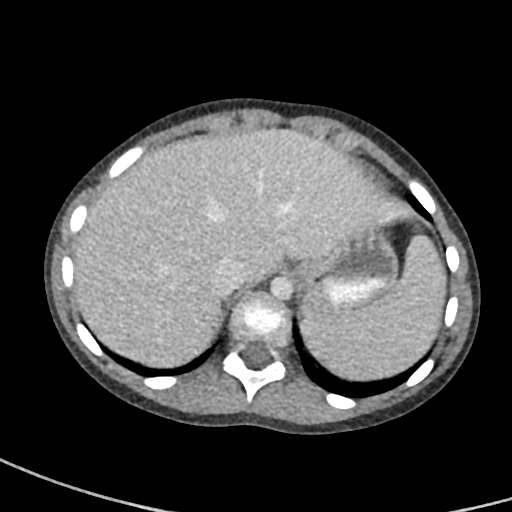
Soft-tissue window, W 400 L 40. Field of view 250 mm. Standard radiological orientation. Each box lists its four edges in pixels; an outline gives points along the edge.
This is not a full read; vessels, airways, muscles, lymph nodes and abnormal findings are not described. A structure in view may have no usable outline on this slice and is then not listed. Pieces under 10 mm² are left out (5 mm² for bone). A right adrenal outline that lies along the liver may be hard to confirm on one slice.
Axial CT, female aged 5, contrast given.
On this slice:
| Organ or tissue | Where |
|---|---|
| Spinal canal | left=244, top=340, right=269, bottom=364 |
| Left lung | outline (306, 361) (324, 376) (344, 386) (359, 387) (367, 386) (369, 384) (382, 384) (389, 380) (398, 378) (402, 375) (406, 376) (401, 382) (378, 393) (372, 393) (370, 395) (343, 395) (341, 393) (331, 391) (317, 383) (305, 369) (304, 363); left=411, top=198, right=425, bottom=215 |
| Heart | outline (357, 160) (364, 162) (378, 170) (387, 179) (388, 185) (386, 187) (380, 187) (369, 180) (357, 167) (355, 163) |
| Liver | outline (269, 129) (298, 132) (330, 147) (365, 179) (398, 201) (410, 216) (386, 223) (372, 221) (357, 225) (323, 251) (299, 258) (285, 257) (275, 270) (255, 279) (248, 278) (246, 268) (238, 259) (224, 260) (212, 276) (219, 300) (215, 329) (206, 345) (184, 363) (148, 365) (108, 346) (95, 333) (81, 310) (75, 277) (80, 235) (98, 198) (135, 165) (161, 150) |
| Spleen | outline (415, 226) (432, 242) (445, 276) (443, 308) (430, 345) (413, 363) (391, 375) (355, 380) (334, 373) (315, 358) (304, 341) (300, 331) (302, 313) (325, 316) (349, 312) (367, 306) (386, 293) (402, 277) |
| Stomach | outline (368, 224) (381, 226) (393, 248) (397, 263) (395, 281) (361, 306) (335, 313) (309, 313) (305, 306) (306, 286) (296, 269) (297, 264) (325, 252) (355, 228) |
| Skeleton | left=62, top=258, right=73, bottom=284; left=70, top=207, right=85, bottom=230; left=78, top=326, right=100, bottom=354; left=110, top=149, right=140, bottom=175; left=146, top=376, right=174, bottom=389; outline (232, 353) (234, 353) (249, 370) (258, 372) (276, 362) (279, 362) (283, 367) (283, 375) (278, 379) (265, 383) (258, 388) (251, 397) (249, 397) (243, 383) (236, 376) (229, 373) (224, 367) (224, 361); left=244, top=306, right=280, bottom=332; left=327, top=394, right=352, bottom=408; left=408, top=361, right=432, bottom=385; left=411, top=183, right=434, bottom=211; left=446, top=247, right=458, bottom=270; left=446, top=298, right=457, bottom=324 |
| Outer skin contour | outline (226, 98) (315, 104) (352, 114) (386, 133) (409, 152) (456, 213) (468, 236) (478, 271) (480, 307) (477, 328) (471, 346) (454, 375) (421, 405) (383, 423) (337, 433) (299, 434) (247, 425) (193, 425) (150, 413) (120, 399) (94, 380) (66, 347) (50, 313) (44, 285) (46, 243) (64, 200) (100, 159) (148, 124) (182, 108) |